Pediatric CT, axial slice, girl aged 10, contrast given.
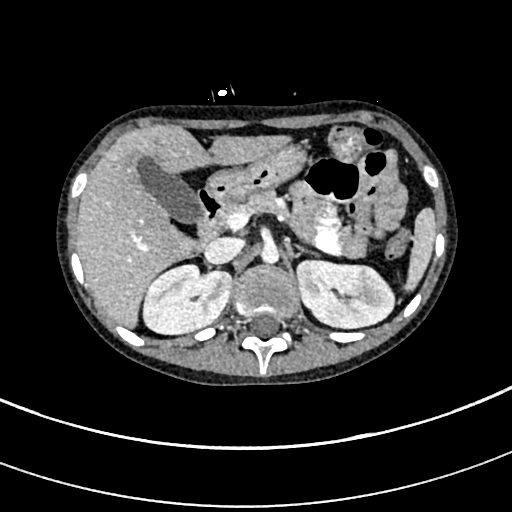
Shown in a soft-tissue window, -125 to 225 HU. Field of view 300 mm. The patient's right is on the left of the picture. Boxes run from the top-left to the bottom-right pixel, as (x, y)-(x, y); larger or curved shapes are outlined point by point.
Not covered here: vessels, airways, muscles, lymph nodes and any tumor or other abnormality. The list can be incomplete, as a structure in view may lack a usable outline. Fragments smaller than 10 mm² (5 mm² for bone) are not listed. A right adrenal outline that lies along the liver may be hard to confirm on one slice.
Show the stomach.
Outline (290, 144) (298, 145) (305, 150) (305, 163) (298, 174) (277, 187) (252, 191) (242, 202) (223, 200) (208, 189) (206, 181) (214, 172) (228, 168) (242, 170).
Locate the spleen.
Outline (428, 207) (433, 212) (435, 223) (433, 249) (419, 281) (411, 291) (407, 292) (403, 289) (403, 286) (408, 277) (410, 257) (414, 241) (415, 221) (420, 211).
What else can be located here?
Spinal canal: outline (264, 317) (270, 318) (276, 325) (276, 331) (268, 337) (260, 336) (254, 329) (255, 323) (259, 319)
Liver: outline (162, 124) (185, 129) (206, 150) (220, 135) (281, 135) (291, 139) (245, 163) (204, 164) (177, 172) (166, 170) (148, 153) (136, 158) (133, 168) (148, 198) (176, 230) (197, 243) (197, 248) (191, 256) (167, 265) (154, 276) (141, 299) (136, 325) (128, 328) (110, 318) (87, 290) (76, 243) (78, 211) (88, 177) (107, 149) (127, 132)
Gallbladder: outline (143, 154) (151, 156) (166, 172) (176, 174) (191, 189) (204, 211) (205, 216) (200, 222) (184, 223) (178, 221) (157, 207) (145, 191) (135, 169) (137, 159)
Pancreas: outline (265, 190) (273, 190) (276, 194) (274, 202) (279, 207) (285, 208) (289, 212) (290, 217) (287, 222) (284, 220) (284, 217) (281, 214) (261, 211) (237, 211) (231, 213) (228, 216) (226, 220) (226, 229) (221, 234) (214, 237) (218, 228) (219, 220) (225, 211) (226, 203) (244, 204) (250, 194)
Duodenum: outline (202, 188) (205, 188) (213, 196) (221, 200) (224, 204) (224, 209) (218, 218) (215, 231) (204, 247) (200, 245) (197, 234) (199, 225) (207, 217) (206, 210) (198, 196) (198, 191); outline (294, 216) (304, 219) (310, 226) (312, 231) (312, 238) (310, 241) (305, 242) (301, 240) (289, 226) (289, 222) (291, 218)
Small intestine: outline (391, 148) (398, 153) (399, 180) (405, 185) (408, 196) (405, 215) (399, 226) (392, 232) (388, 231) (382, 239) (370, 237) (365, 255) (358, 259) (331, 255) (313, 246) (311, 224) (304, 217) (292, 213) (289, 185) (300, 180) (308, 166) (318, 158) (355, 162) (371, 150)
Large intestine: outline (337, 125) (360, 128) (372, 127) (379, 130) (383, 134) (384, 140) (379, 147) (367, 150) (355, 160) (345, 160) (333, 155) (329, 150) (328, 134) (331, 128); outline (402, 227) (406, 228) (410, 232) (408, 243) (401, 255) (392, 259) (388, 259) (385, 256) (385, 250) (388, 240) (394, 236)
Right kidney: outline (185, 264) (194, 264) (201, 274) (212, 271) (229, 274) (231, 288) (228, 299) (216, 319) (204, 327) (182, 334) (157, 333) (148, 328) (143, 319) (143, 305) (148, 288) (163, 273)
Left kidney: outline (306, 260) (369, 266) (394, 294) (391, 311) (382, 320) (364, 327) (336, 328) (323, 323) (304, 305) (300, 295) (296, 268) (300, 262)
Skeleton: (71, 254)-(83, 282); (72, 174)-(86, 196); (116, 327)-(143, 345); (195, 328)-(214, 340); (237, 303)-(244, 313); outline (284, 333) (288, 334) (290, 338) (289, 340) (285, 341) (286, 348) (280, 351) (274, 351) (269, 357) (269, 360) (265, 368) (265, 372) (261, 373) (259, 365) (260, 363) (256, 353) (250, 348) (245, 348) (242, 345) (242, 342) (247, 337) (251, 336) (254, 336) (263, 342) (266, 342) (274, 337) (280, 337) (284, 339); (254, 306)-(272, 311); (330, 332)-(363, 342); (404, 295)-(420, 316); (424, 167)-(437, 186); (435, 234)-(444, 255)
Outer skin contour: outline (327, 100) (359, 100) (397, 115) (427, 143) (445, 171) (455, 204) (457, 245) (445, 284) (427, 316) (396, 346) (350, 371) (319, 381) (288, 385) (193, 383) (141, 365) (109, 345) (78, 308) (64, 279) (56, 247) (56, 216) (64, 181) (70, 167) (94, 135) (127, 112) (158, 104) (281, 107)